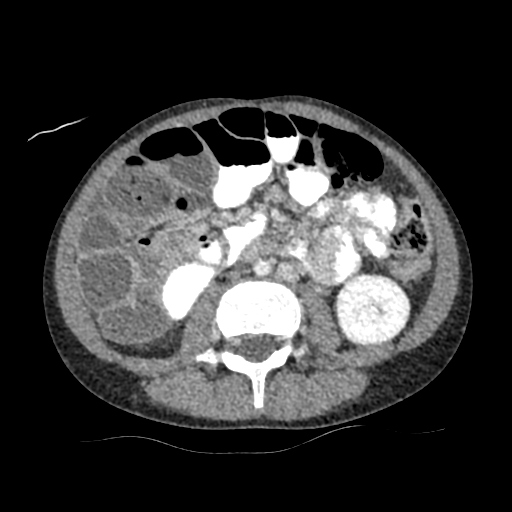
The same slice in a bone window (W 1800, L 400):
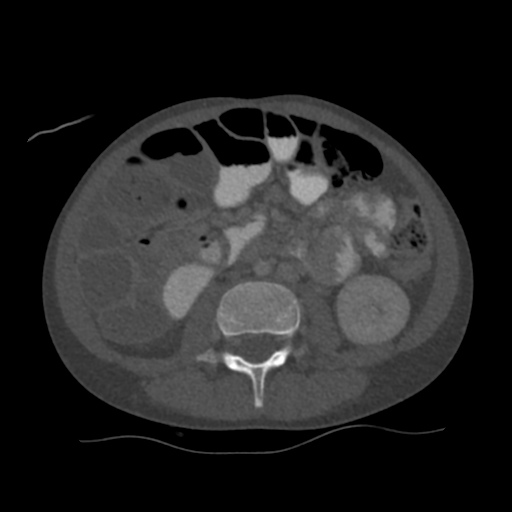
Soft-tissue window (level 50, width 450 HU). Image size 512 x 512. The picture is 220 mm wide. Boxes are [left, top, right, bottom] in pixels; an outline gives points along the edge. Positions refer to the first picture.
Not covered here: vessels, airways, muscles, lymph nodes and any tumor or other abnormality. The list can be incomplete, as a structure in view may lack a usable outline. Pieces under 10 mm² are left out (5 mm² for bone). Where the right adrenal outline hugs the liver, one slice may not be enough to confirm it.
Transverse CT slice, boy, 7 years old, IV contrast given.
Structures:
Small intestine: outline 237,106 255,106 285,115 296,133 309,141 314,163 327,176 332,190 339,190 348,182 383,187 396,207 395,225 387,239 388,254 383,258 367,255 361,262 359,273 332,287 312,279 300,262 289,256 268,255 248,265 232,265 216,275 185,316 176,321 162,298 163,264 155,257 138,253 133,246 134,240 158,226 214,205 213,191 220,178 220,165 192,125. Large intestine at outline 179,125 188,127 202,139 217,164 218,176 211,190 213,201 208,207 155,225 133,238 131,246 136,254 161,265 161,304 171,322 169,328 152,341 113,342 103,336 82,295 77,271 80,228 98,194 134,147 154,132; outline 289,113 326,122 371,140 382,153 384,166 382,176 369,182 348,179 342,187 332,187 329,175 315,160 312,143 298,132 288,116; outline 398,192 408,197 418,196 420,198 434,243 434,256 429,271 420,279 407,284 396,280 388,269 390,238 398,224 396,199. Left kidney at outline 358,274 374,274 389,278 399,286 407,298 410,308 407,319 400,330 389,339 372,344 355,343 345,335 339,323 337,296 342,287. Bones: [196, 349, 217, 363]; outline 241,282 273,282 281,284 292,292 300,306 300,322 290,337 264,332 241,333 227,338 222,333 215,320 220,300 225,292; outline 288,344 291,347 291,351 284,363 277,367 271,368 265,375 263,388 263,405 259,408 255,407 253,403 254,390 251,378 245,373 230,369 219,356 223,352 227,351 235,355 239,355 249,362 258,363 266,360 276,350 279,350. Skin surface: outline 278,94 302,94 304,98 331,104 354,115 408,152 442,192 459,222 471,263 471,304 465,330 455,352 430,382 408,397 370,415 317,429 186,428 146,419 108,403 86,388 66,366 46,320 44,264 52,232 65,204 97,158 122,135 153,116 204,97 257,98.